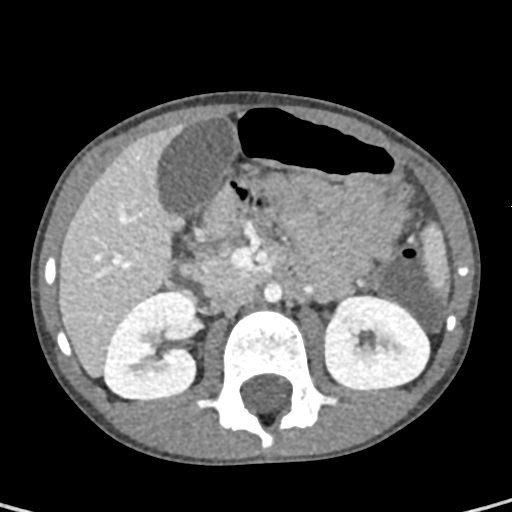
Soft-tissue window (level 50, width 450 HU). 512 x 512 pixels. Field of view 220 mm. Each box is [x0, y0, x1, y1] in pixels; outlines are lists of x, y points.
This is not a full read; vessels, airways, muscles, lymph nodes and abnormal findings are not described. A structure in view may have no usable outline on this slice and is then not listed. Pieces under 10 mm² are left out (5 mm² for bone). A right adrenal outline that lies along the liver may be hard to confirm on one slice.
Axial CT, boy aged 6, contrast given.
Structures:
| Structure | Location |
|---|---|
| Spinal canal | outline 258,374 274,374 281,376 288,381 291,387 291,392 289,399 285,404 271,410 261,411 253,409 246,403 241,393 242,384 248,378 |
| Liver | outline 175,126 179,127 155,158 152,179 160,208 172,216 182,217 184,223 171,235 171,255 161,283 130,308 115,326 107,343 101,371 94,377 80,360 62,316 60,270 64,241 83,201 112,162 135,141 |
| Gallbladder | outline 209,116 221,116 231,122 236,138 233,157 217,187 200,208 184,215 172,214 162,207 157,196 156,162 164,146 181,128 |
| Spleen | outline 429,222 434,222 439,227 443,238 447,258 447,277 444,285 440,289 436,289 431,282 422,242 422,230 |
| Pancreas | outline 216,256 226,257 232,265 239,270 252,268 258,269 262,273 262,277 257,283 251,286 240,289 226,290 218,293 209,286 205,278 192,266 192,264 197,260 |
| Duodenum | outline 177,260 184,262 196,271 215,295 217,299 217,305 211,312 202,312 197,307 194,299 190,295 166,286 164,282 166,271 169,265 |
| Small intestine | outline 277,171 307,174 330,184 356,178 373,180 387,186 391,204 406,205 413,212 396,242 374,260 365,275 354,281 353,293 331,301 312,300 307,303 286,296 268,271 267,247 273,241 286,246 291,241 275,222 263,217 246,215 225,237 212,241 204,237 206,212 230,177 |
| Large intestine | outline 259,105 277,106 383,145 398,160 404,178 414,186 412,197 404,203 393,203 390,187 378,179 358,176 335,180 245,157 238,148 236,122 247,108; outline 399,246 413,246 421,250 428,279 434,290 441,291 448,281 442,322 435,332 425,329 399,304 366,288 368,274 380,257 |
| Right kidney | outline 163,292 188,296 193,301 195,312 178,338 169,339 160,333 153,358 159,360 167,350 179,348 193,358 195,374 188,386 165,397 122,397 108,387 103,375 111,338 122,320 138,304 |
| Left kidney | outline 355,296 391,302 408,313 423,330 429,343 429,353 415,377 388,387 355,388 340,383 331,375 325,362 326,332 340,303 |
| Bones | [45, 258, 55, 283]; [58, 333, 70, 354]; outline 259,311 276,312 296,326 314,388 326,398 335,400 319,406 317,418 310,426 281,428 282,418 291,411 291,382 273,372 256,374 244,380 239,387 240,397 243,406 271,436 271,444 266,447 256,433 224,427 213,405 201,407 198,404 200,400 213,402 218,399 224,383 224,354 230,334 244,317; [447, 316, 455, 329]; [458, 268, 467, 275] |
| Skin surface | outline 224,91 313,98 368,115 407,137 435,158 454,180 468,207 479,248 480,281 475,320 465,356 450,383 424,412 392,435 360,451 321,460 241,465 198,465 154,457 124,445 98,427 60,385 42,351 31,304 31,257 42,214 65,168 93,139 136,113 171,100 |